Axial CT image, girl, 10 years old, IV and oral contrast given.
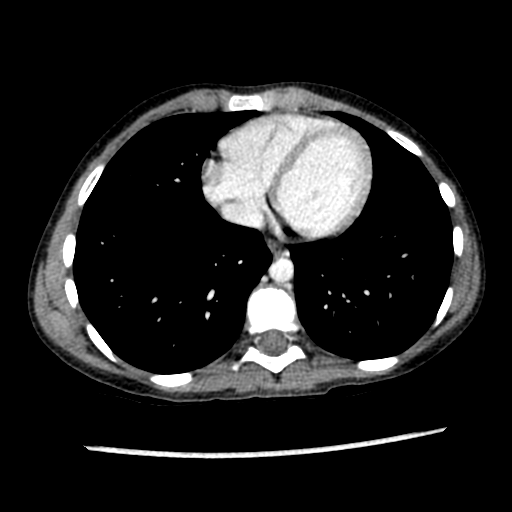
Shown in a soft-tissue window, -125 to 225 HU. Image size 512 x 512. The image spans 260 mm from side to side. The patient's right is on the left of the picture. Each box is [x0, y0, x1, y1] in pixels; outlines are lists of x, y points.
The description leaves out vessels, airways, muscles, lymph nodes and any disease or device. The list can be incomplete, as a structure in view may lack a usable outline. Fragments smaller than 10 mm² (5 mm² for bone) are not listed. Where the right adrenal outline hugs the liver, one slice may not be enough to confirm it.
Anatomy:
- Spinal canal: [259, 329, 287, 354]
- Right lung: outline 245,111 252,112 252,115 228,129 207,152 199,170 199,182 203,199 222,220 256,230 261,235 271,261 247,296 239,333 221,354 204,365 177,373 157,373 138,367 110,347 80,303 74,278 74,256 86,201 118,151 151,124 180,114 with a hole 211,287 216,294 207,302 205,295
- Left lung: outline 339,112 355,116 381,130 414,155 435,183 451,224 453,256 447,287 435,316 408,347 385,357 354,359 334,353 310,336 298,315 291,246 321,246 339,237 360,216 372,190 372,150 355,127 336,116
- Heart: outline 273,112 328,116 353,128 367,144 371,158 368,193 355,219 343,230 323,238 284,241 267,230 224,218 206,201 201,169 215,143 243,123
- Esophagus: [266, 238, 288, 256]
- Bones: [62, 236, 75, 265]; [65, 280, 77, 306]; [78, 166, 101, 203]; outline 88,326 91,326 97,332 109,348 114,358 113,359 109,358 93,342 88,333; [152, 374, 190, 386]; [229, 96, 261, 109]; outline 292,346 296,346 299,348 302,351 303,356 296,358 279,371 272,371 253,360 243,359 244,355 250,348 254,348 260,353 267,356 275,357 285,353; [248, 288, 295, 331]; [360, 358, 396, 371]; [389, 131, 420, 154]; [437, 289, 452, 322]; [440, 184, 454, 205]; [453, 228, 463, 254]
- Skin surface: outline 288,81 321,83 357,94 406,122 443,158 473,211 484,252 484,293 469,325 442,351 403,375 307,399 176,404 109,387 62,361 45,345 32,325 27,304 28,280 36,248 54,206 91,146 136,105 171,88 197,83 255,85